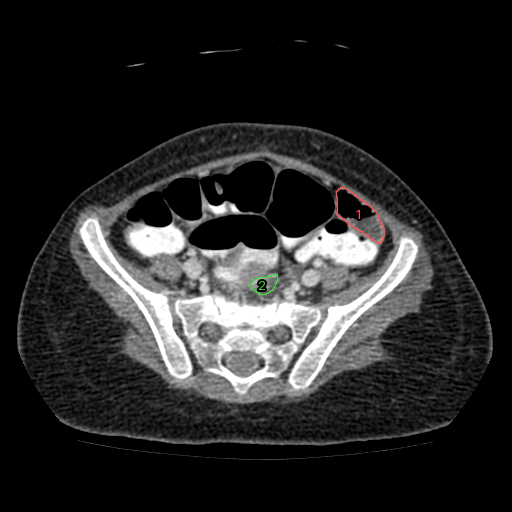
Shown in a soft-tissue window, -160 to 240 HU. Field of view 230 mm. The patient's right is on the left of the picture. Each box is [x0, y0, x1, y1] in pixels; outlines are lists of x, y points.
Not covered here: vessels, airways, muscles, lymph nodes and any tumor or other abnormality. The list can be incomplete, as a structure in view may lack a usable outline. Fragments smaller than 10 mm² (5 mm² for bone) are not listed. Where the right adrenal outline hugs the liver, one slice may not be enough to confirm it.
CT, axial slice, 3-year-old boy, IV and oral contrast given.
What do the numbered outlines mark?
1: small intestine
2: rectum
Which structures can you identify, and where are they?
Small intestine: outline 340,187 348,189 369,204 377,212 384,228 384,236 381,243 376,242 336,214 336,191
Large intestine: outline 249,159 265,159 278,167 296,168 327,187 335,198 334,214 377,246 374,262 360,269 333,264 320,255 299,262 284,249 280,240 278,269 270,274 256,275 248,283 248,292 234,295 223,281 211,275 211,268 217,262 199,253 187,238 184,250 150,258 142,257 126,246 123,235 129,222 124,212 139,195 158,188 175,176 200,178 218,167
Rectum: [250, 274, 277, 294]
Bones: outline 89,219 97,222 103,239 118,264 142,287 166,297 173,331 183,344 191,367 187,376 181,378 170,372 143,312 134,299 90,253 80,232 84,223; outline 204,296 221,297 239,306 264,307 284,302 304,304 315,310 318,326 299,346 280,375 258,379 244,393 238,394 225,376 216,375 203,366 176,312 178,300 with a hole 205,319 221,324 222,340 206,338 199,332 198,325 with a hole 278,322 290,326 293,339 271,346 265,339 with a hole 232,348 254,349 265,358 266,366 246,378 234,375 220,360 223,353; outline 404,238 411,240 416,246 415,256 405,275 390,291 348,326 329,352 316,378 303,389 294,389 289,380 290,374 303,352 317,337 328,317 328,309 349,304 370,289 387,271
Skin surface: outline 224,122 300,125 339,136 390,168 438,220 481,296 491,327 491,350 485,367 466,400 446,423 410,437 332,446 171,445 81,431 63,421 48,404 22,358 17,340 17,319 30,268 54,225 77,196 120,166 178,134